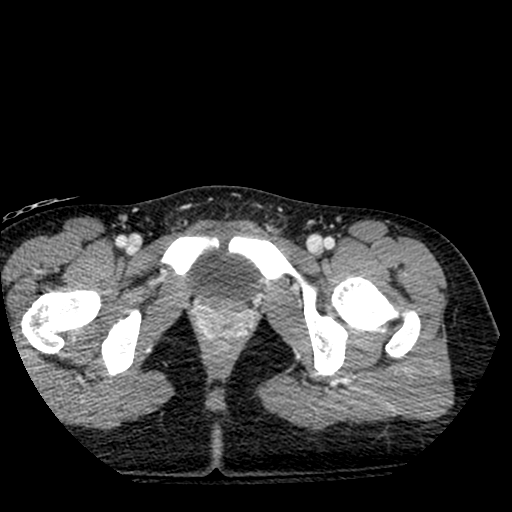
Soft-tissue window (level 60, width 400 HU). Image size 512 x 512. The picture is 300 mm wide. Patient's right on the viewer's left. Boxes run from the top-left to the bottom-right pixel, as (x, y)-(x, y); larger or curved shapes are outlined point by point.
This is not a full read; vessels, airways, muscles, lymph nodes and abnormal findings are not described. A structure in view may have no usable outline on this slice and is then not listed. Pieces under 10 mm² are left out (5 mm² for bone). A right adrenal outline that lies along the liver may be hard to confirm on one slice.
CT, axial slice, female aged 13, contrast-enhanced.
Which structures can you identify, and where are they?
- Right proximal femur: outline (81, 290) (92, 290) (99, 294) (101, 306) (97, 315) (85, 325) (59, 333) (58, 335) (64, 339) (64, 344) (56, 353) (49, 354) (36, 349) (28, 341) (21, 328) (22, 317) (33, 302) (47, 293)
- Urinary bladder: outline (205, 250) (240, 254) (257, 268) (260, 276) (259, 281) (248, 301) (241, 304) (215, 304) (197, 294) (190, 282) (189, 273) (195, 260)
- Rectum: (206, 338)-(235, 352)
- Left proximal femur: outline (349, 277) (360, 277) (369, 281) (393, 306) (416, 312) (420, 323) (419, 333) (414, 345) (402, 358) (392, 358) (385, 350) (385, 345) (403, 325) (404, 322) (401, 319) (388, 320) (375, 329) (365, 330) (348, 324) (334, 308) (332, 302) (334, 289)
- Other bones: (101, 310)-(141, 375); outline (185, 236) (206, 237) (209, 239) (216, 238) (218, 241) (218, 245) (211, 245) (205, 248) (196, 257) (188, 270) (183, 275) (181, 275) (177, 274) (168, 263) (163, 262) (161, 260) (171, 243) (179, 237); outline (235, 236) (257, 238) (272, 243) (302, 280) (314, 289) (316, 311) (322, 317) (331, 316) (347, 332) (343, 363) (331, 375) (316, 373) (313, 349) (304, 317) (303, 289) (298, 279) (285, 272) (266, 282) (266, 278) (248, 257) (228, 249) (230, 241)
- Skin surface: outline (210, 185) (245, 186) (306, 202) (374, 208) (400, 214) (434, 228) (465, 257) (483, 289) (499, 334) (485, 369) (467, 400) (446, 427) (401, 466) (378, 477) (335, 481) (141, 483) (117, 471) (84, 446) (43, 399) (20, 356) (6, 314) (0, 272) (2, 231) (17, 220) (59, 206) (125, 205)